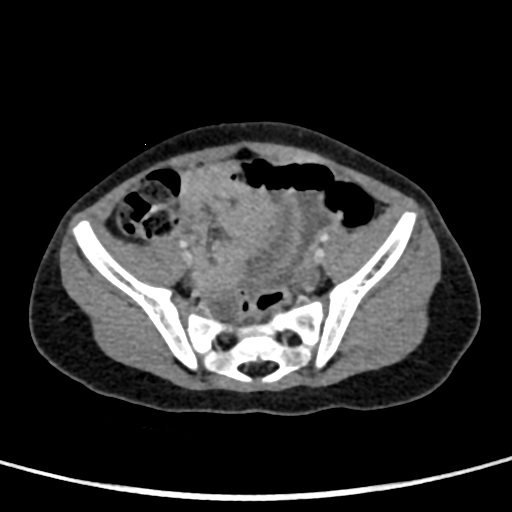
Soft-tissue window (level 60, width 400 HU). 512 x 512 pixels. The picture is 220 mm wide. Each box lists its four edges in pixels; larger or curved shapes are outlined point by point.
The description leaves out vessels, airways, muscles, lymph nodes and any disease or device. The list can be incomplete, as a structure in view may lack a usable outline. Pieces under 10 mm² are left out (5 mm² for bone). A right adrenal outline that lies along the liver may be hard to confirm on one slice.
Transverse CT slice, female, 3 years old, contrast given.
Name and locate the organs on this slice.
| Label | Position |
|---|---|
| Large intestine | outline (167, 166) (177, 169) (182, 180) (180, 194) (173, 203) (173, 208) (180, 219) (179, 232) (172, 237) (159, 240) (124, 233) (116, 222) (120, 199) (143, 174) (154, 168); left=235, top=286, right=292, bottom=320; left=322, top=180, right=375, bottom=228 |
| Small intestine | outline (255, 156) (278, 164) (314, 161) (330, 167) (337, 178) (323, 191) (320, 203) (335, 219) (336, 225) (320, 234) (311, 258) (296, 269) (290, 283) (253, 294) (244, 286) (237, 286) (231, 291) (216, 291) (205, 296) (192, 279) (192, 251) (181, 236) (183, 221) (174, 207) (182, 193) (183, 173) (193, 166) with a hole (289, 192) (296, 198) (299, 218) (294, 248) (287, 261) (273, 274) (260, 281) (247, 280) (241, 275) (241, 264) (267, 238) (277, 218) (280, 201) |
| Gonads (ovaries) | left=207, top=293, right=235, bottom=319; left=295, top=264, right=320, bottom=287 |
| Urinary bladder | outline (289, 194) (293, 196) (295, 201) (297, 228) (295, 239) (287, 258) (277, 269) (261, 279) (256, 280) (245, 277) (242, 273) (244, 261) (267, 240) (278, 220) (282, 201) |
| Bones | outline (81, 221) (89, 223) (103, 248) (138, 281) (170, 291) (169, 299) (177, 310) (178, 319) (196, 358) (195, 368) (189, 367) (174, 354) (145, 310) (104, 276) (89, 260) (73, 230); left=188, top=314, right=223, bottom=353; outline (313, 302) (319, 302) (322, 309) (318, 339) (313, 345) (306, 344) (297, 331) (288, 327) (275, 329) (268, 335) (283, 347) (303, 346) (309, 349) (308, 359) (298, 369) (274, 381) (263, 381) (278, 370) (280, 364) (272, 359) (259, 357) (244, 361) (236, 367) (239, 372) (250, 378) (249, 381) (242, 381) (207, 367) (205, 359) (210, 352) (229, 352) (244, 338) (239, 332) (240, 327) (267, 324) (278, 314) (287, 313); outline (406, 212) (414, 213) (415, 219) (403, 251) (393, 266) (361, 298) (335, 351) (319, 367) (316, 360) (329, 313) (331, 292) (369, 261) |
| Skin surface | outline (252, 120) (287, 122) (326, 134) (396, 170) (417, 184) (437, 207) (471, 269) (479, 295) (479, 324) (461, 359) (430, 393) (409, 403) (383, 409) (331, 409) (305, 415) (170, 413) (97, 393) (58, 370) (39, 351) (29, 321) (32, 287) (48, 243) (69, 208) (125, 162) (171, 136) (210, 124) |